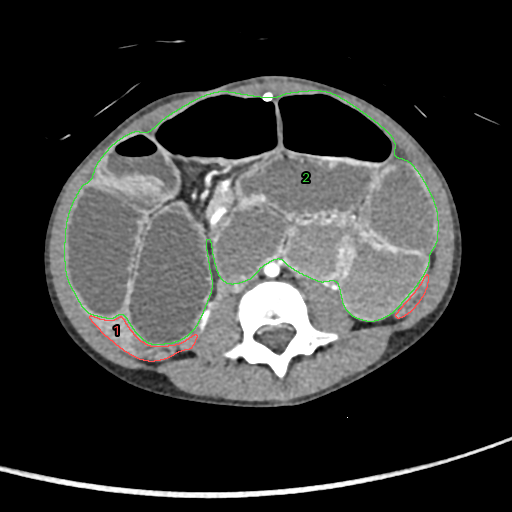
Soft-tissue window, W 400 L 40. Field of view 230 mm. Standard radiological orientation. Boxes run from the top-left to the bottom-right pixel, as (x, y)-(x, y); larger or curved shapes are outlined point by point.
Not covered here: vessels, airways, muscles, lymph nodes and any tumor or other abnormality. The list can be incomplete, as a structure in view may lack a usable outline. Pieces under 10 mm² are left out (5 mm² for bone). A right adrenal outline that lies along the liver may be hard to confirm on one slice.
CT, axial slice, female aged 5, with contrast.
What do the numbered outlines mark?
1: large bowel
2: small bowel
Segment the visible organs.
Small bowel: outline (308, 90) (335, 94) (383, 127) (393, 138) (394, 154) (414, 166) (433, 198) (438, 220) (437, 241) (423, 276) (392, 313) (374, 321) (356, 318) (345, 309) (335, 281) (312, 279) (278, 258) (265, 264) (250, 279) (226, 283) (216, 270) (209, 239) (206, 240) (206, 249) (212, 279) (211, 293) (197, 325) (184, 338) (172, 343) (151, 344) (134, 331) (122, 314) (106, 318) (90, 314) (81, 306) (65, 271) (66, 221) (76, 194) (92, 177) (97, 162) (112, 144) (131, 132) (149, 131) (172, 112) (213, 92) (276, 97)
Large bowel: outline (90, 315) (105, 320) (113, 320) (121, 316) (133, 333) (141, 341) (151, 346) (178, 344) (194, 334) (196, 334) (197, 337) (194, 344) (189, 349) (179, 351) (160, 360) (143, 360) (124, 351) (105, 336) (91, 321) (89, 318); outline (426, 274) (428, 275) (428, 282) (423, 296) (410, 312) (402, 317) (397, 318) (395, 314) (419, 286)
Bone: outline (272, 281) (286, 283) (299, 292) (306, 306) (308, 321) (314, 329) (337, 336) (318, 345) (310, 354) (298, 353) (292, 356) (281, 377) (268, 363) (250, 363) (241, 355) (232, 358) (225, 354) (244, 340) (244, 331) (238, 316) (243, 296) (257, 285) with a hole (281, 322) (292, 324) (296, 334) (285, 351) (277, 355) (256, 342) (252, 334) (261, 325) (275, 325)
Body surface (skin): outline (264, 76) (293, 78) (361, 102) (396, 123) (425, 150) (447, 183) (459, 221) (461, 257) (453, 293) (435, 323) (412, 345) (359, 379) (310, 401) (279, 407) (219, 405) (173, 398) (134, 386) (92, 359) (68, 334) (56, 314) (48, 292) (44, 264) (46, 231) (54, 204) (65, 182) (86, 155) (144, 106) (171, 96) (173, 92) (208, 89) (238, 79) (243, 81)